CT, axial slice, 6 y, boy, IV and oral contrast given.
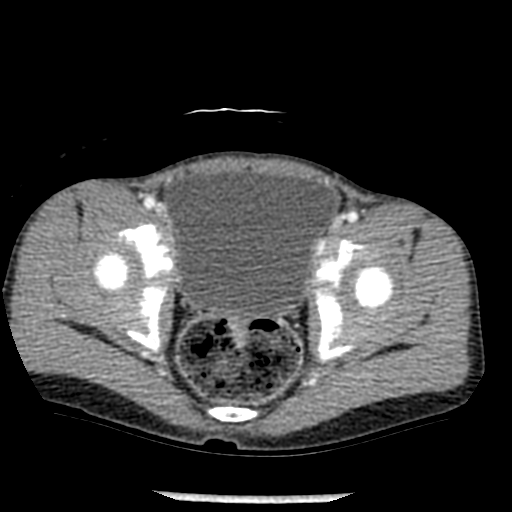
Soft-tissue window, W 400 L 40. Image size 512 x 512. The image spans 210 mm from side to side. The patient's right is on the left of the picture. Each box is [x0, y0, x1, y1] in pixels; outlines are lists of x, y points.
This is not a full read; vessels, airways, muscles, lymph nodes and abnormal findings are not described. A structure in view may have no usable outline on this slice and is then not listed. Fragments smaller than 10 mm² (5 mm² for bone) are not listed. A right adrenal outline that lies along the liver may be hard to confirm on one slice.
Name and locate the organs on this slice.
[{"structure": "right femoral head", "location": ["outline 106,253 116,253 120,255 124,259 127,268 127,278 124,284 120,288 112,291 100,287 95,282 93,277 93,266 96,259 99,256"]},
{"structure": "urinary bladder", "location": ["outline 220,169 308,175 324,180 336,190 339,199 337,210 315,244 309,287 302,302 294,309 283,313 255,314 213,311 196,309 184,299 179,286 175,239 164,206 164,191 173,180 186,174"]},
{"structure": "rectum", "location": ["outline 212,314 277,318 289,325 303,345 302,367 293,383 267,401 250,404 215,403 197,394 178,367 175,347 186,323"]},
{"structure": "left femoral head", "location": ["outline 369,267 382,268 386,271 391,280 391,291 389,297 385,302 375,307 364,307 358,302 356,298 356,281 358,275 362,270"]},
{"structure": "other bones", "location": ["outline 147,224 151,224 155,227 155,231 159,234 159,238 156,244 163,245 168,249 163,255 168,257 172,262 170,269 159,270 156,274 150,277 146,276 144,263 142,261 141,254 136,248 135,242 133,240 129,242 126,240 124,235 120,236 119,234 124,230 133,230 139,226", "outline 152,286 155,288 165,289 157,314 157,336 159,339 159,345 155,350 132,338 128,334 128,331 131,330 145,336 147,336 150,332 147,325 148,323 145,321 148,320 149,317 144,316 140,312 142,308 140,302 144,298 142,294 144,289", "[209, 407, 256, 421]", "outline 342,240 346,240 354,245 362,247 354,248 351,251 352,256 348,263 339,271 340,276 338,283 335,286 333,281 327,279 319,280 316,275 316,272 325,260 335,261 338,258 338,250", "outline 318,291 322,294 330,295 335,298 335,301 339,305 339,310 342,315 341,323 338,326 340,331 337,336 334,337 328,344 328,348 331,350 339,346 351,346 348,350 344,351 339,355 327,359 322,359 318,350 322,330 318,304 316,302 318,298"]},
{"structure": "outer skin contour", "location": ["outline 229,150 281,153 319,163 367,188 426,208 456,232 470,255 475,271 484,346 481,373 460,404 433,417 340,443 301,450 259,452 223,444 171,441 64,407 41,392 21,357 1,306 4,301 1,273 30,215 50,196 77,182 143,174 191,156"]}]